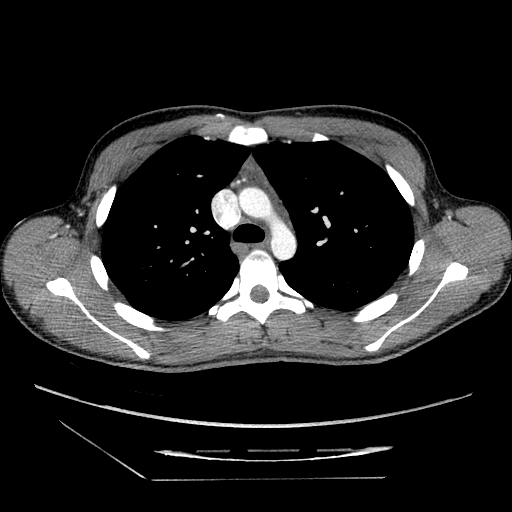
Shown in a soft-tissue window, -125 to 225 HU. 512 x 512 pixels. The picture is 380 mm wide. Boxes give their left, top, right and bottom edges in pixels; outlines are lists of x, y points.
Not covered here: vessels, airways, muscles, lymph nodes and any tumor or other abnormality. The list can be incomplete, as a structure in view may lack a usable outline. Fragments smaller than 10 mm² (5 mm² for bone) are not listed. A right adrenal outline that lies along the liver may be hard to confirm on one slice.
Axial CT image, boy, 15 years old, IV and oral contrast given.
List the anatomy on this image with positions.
Vertebral canal at left=251, top=284, right=268, bottom=302. The right lung is at outline (188, 136) (197, 136) (208, 142) (220, 140) (244, 146) (249, 151) (231, 180) (209, 201) (211, 217) (228, 235) (227, 245) (237, 259) (237, 271) (229, 288) (204, 311) (184, 319) (163, 319) (137, 309) (108, 274) (102, 259) (104, 226) (122, 185) (160, 149) with a hole (191, 225) (198, 230) (194, 234) (189, 231) with a hole (206, 229) (210, 231) (213, 239) (202, 233) with a hole (192, 256) (195, 259) (187, 266) (179, 266) (181, 261); area 101.4 cm². Left lung at outline (273, 142) (339, 144) (381, 169) (405, 201) (413, 229) (409, 258) (391, 284) (375, 298) (351, 309) (336, 309) (312, 301) (288, 284) (280, 264) (296, 254) (298, 238) (290, 213) (264, 172) (264, 147) with a hole (315, 205) (320, 209) (313, 214) (310, 210) with a hole (323, 215) (332, 223) (329, 229) (323, 224) with a hole (326, 236) (330, 241) (318, 247) (315, 243); area 97.9 cm². Thymus at outline (250, 155) (254, 158) (265, 177) (264, 181) (243, 176) (238, 173); area 2.2 cm². Esophagus: left=251, top=242, right=268, bottom=249. Bone: outline (58, 278) (64, 278) (69, 282) (74, 295) (94, 319) (114, 333) (131, 341) (145, 350) (149, 354) (148, 357) (140, 357) (125, 342) (102, 329) (88, 317) (73, 300) (66, 296) (56, 295) (50, 291) (46, 284) (49, 281); left=91, top=256, right=107, bottom=289; outline (113, 187) (115, 189) (115, 193) (109, 210) (103, 222) (98, 225) (96, 223) (96, 212) (98, 206) (103, 197); outline (118, 303) (129, 306) (146, 315) (150, 318) (151, 324) (159, 329) (149, 330) (131, 324) (117, 312) (115, 305); outline (245, 260) (271, 261) (276, 269) (276, 275) (281, 276) (285, 283) (299, 295) (292, 295) (279, 288) (276, 291) (282, 297) (299, 300) (303, 304) (304, 310) (296, 312) (286, 308) (274, 309) (263, 322) (241, 310) (232, 314) (225, 321) (219, 319) (215, 314) (211, 314) (209, 311) (212, 307) (219, 308) (240, 296) (238, 291) (228, 298) (224, 297) (235, 279) (240, 279) (240, 268) with a hole (256, 284) (265, 286) (269, 292) (268, 299) (263, 303) (256, 303) (250, 299) (250, 290); left=229, top=127, right=266, bottom=144; left=313, top=134, right=326, bottom=140; outline (390, 294) (394, 294) (396, 296) (396, 300) (387, 311) (366, 321) (362, 322) (355, 320) (368, 305); outline (453, 262) (457, 262) (467, 268) (468, 271) (466, 276) (461, 280) (454, 280) (444, 284) (439, 289) (432, 300) (415, 317) (391, 331) (376, 350) (367, 350) (367, 345) (378, 340) (390, 328) (408, 318) (427, 302) (442, 280) (447, 267); outline (388, 166) (396, 171) (409, 186) (414, 200) (412, 204) (405, 199) (391, 178) (387, 170); left=409, top=240, right=424, bottom=273. Body surface (skin): outline (320, 104) (368, 108) (401, 121) (424, 143) (435, 172) (448, 191) (462, 198) (490, 204) (503, 213) (510, 222) (510, 284) (492, 305) (426, 343) (379, 363) (326, 365) (276, 361) (161, 373) (119, 367) (66, 353) (30, 332) (6, 303) (1, 292) (1, 240) (24, 218) (57, 206) (70, 196) (91, 149) (112, 127) (138, 114) (174, 106) (208, 105) (254, 112).